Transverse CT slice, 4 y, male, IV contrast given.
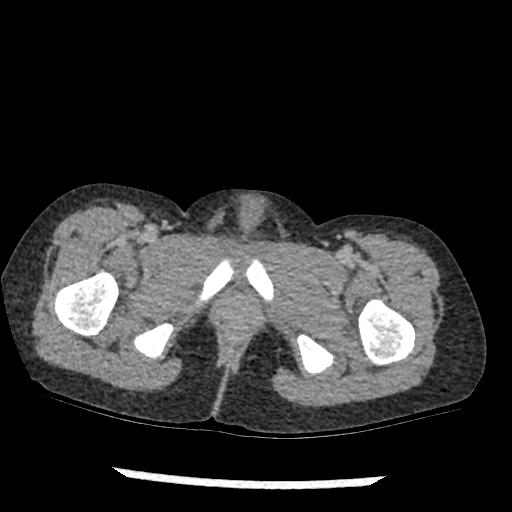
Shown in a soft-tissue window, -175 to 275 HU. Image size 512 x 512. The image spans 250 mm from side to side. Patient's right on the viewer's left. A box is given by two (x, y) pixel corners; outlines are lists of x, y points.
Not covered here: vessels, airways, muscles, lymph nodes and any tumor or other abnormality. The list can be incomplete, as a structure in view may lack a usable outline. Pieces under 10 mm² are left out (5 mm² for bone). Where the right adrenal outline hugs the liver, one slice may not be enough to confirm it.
Anatomy:
[{"structure": "right proximal femur", "location": ["outline (101, 271) (106, 271) (113, 276) (117, 283) (118, 296) (103, 328) (92, 336) (81, 335) (69, 329) (60, 321) (56, 311) (56, 298) (62, 288) (90, 278)"]},
{"structure": "gonad (testis)", "location": ["(208, 212)-(223, 228)"]},
{"structure": "rectum", "location": ["(223, 306)-(247, 326)"]},
{"structure": "left proximal femur", "location": ["outline (374, 299) (380, 300) (413, 326) (415, 332) (413, 347) (404, 358) (398, 361) (386, 364) (375, 363) (365, 352) (358, 326) (358, 316) (367, 302)"]},
{"structure": "other bones", "location": ["outline (164, 323) (170, 324) (173, 329) (161, 353) (158, 356) (150, 357) (137, 349) (134, 343) (134, 340) (137, 336) (149, 330) (152, 330)", "outline (224, 260) (228, 261) (233, 271) (231, 277) (221, 288) (207, 299) (200, 299) (206, 278)", "outline (254, 260) (257, 260) (262, 265) (272, 283) (273, 296) (269, 300) (265, 299) (260, 294) (250, 283) (246, 275) (248, 268)", "(297, 335)-(333, 373)"]},
{"structure": "skin surface", "location": ["outline (90, 184) (138, 188) (179, 203) (188, 203) (222, 190) (260, 190) (282, 196) (321, 220) (370, 214) (416, 222) (434, 233) (448, 248) (473, 295) (485, 337) (485, 359) (479, 378) (467, 395) (450, 405) (360, 427) (315, 433) (263, 433) (214, 422) (151, 421) (113, 413) (54, 393) (33, 377) (22, 358) (1, 300) (1, 269) (43, 210) (67, 192)"]}]